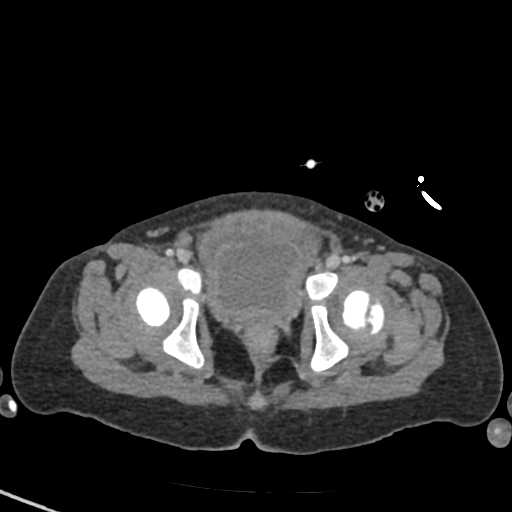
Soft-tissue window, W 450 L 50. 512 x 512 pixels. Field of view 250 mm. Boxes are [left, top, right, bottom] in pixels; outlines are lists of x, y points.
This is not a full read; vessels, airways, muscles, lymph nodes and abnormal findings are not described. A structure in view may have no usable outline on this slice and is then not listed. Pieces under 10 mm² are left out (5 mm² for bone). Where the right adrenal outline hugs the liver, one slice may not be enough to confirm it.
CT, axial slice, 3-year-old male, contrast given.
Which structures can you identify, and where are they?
Right femoral head: [136, 288, 168, 325]; 2.3 cm²
Urinary bladder: outline 248,219 271,219 295,225 310,233 317,243 316,253 299,280 297,307 287,315 241,318 218,313 209,305 208,282 198,249 199,238 214,226; 22.7 cm²
Rectum: [243, 324, 276, 358]; 2.3 cm²
Left femoral head: [343, 291, 368, 328]; [368, 301, 383, 333]; 2.7 cm²
Other bones: outline 189,298 197,304 195,338 197,346 203,357 203,363 199,367 189,365 167,353 164,349 164,341 180,324 184,314 184,301; [178, 269, 200, 292]; [306, 273, 337, 299]; outline 318,305 325,309 327,322 330,329 347,347 347,353 344,357 326,369 320,371 314,370 311,365 312,357 316,348 316,331 312,309 314,306
Skin surface: outline 246,190 283,192 312,199 368,222 392,238 450,266 473,291 497,342 503,378 510,395 502,392 492,416 511,420 510,445 495,443 476,427 436,422 404,429 357,447 303,455 277,453 252,445 200,451 132,435 68,413 23,410 1,417 1,410 24,407 12,389 10,376 8,374 3,380 1,376 8,367 26,319 61,264 131,224 195,200